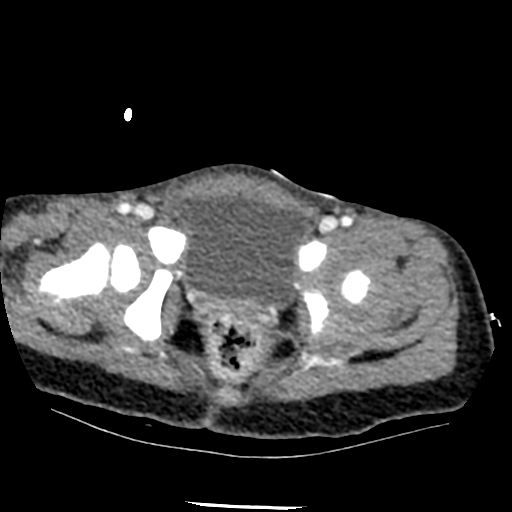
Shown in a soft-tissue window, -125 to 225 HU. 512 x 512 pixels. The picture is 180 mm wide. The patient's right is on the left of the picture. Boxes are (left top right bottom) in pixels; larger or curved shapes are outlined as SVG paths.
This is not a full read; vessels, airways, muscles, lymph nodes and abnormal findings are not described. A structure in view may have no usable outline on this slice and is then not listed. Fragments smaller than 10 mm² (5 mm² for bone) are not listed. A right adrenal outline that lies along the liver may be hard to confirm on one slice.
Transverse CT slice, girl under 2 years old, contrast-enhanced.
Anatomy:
Right femoral head: outline M96 242L103 244L110 255L121 245L132 250L139 269V279L133 287L120 291L106 283L97 293L65 298L39 290L40 282L47 272L75 262Z; 4.4 cm²
Urinary bladder: outline M214 195L242 196L280 204L305 216L307 228L297 246L293 263L295 293L285 306L263 309L248 299L208 295L185 282L188 207L198 198Z; 13.9 cm²
Rectum: outline M223 312L235 314L258 324L266 331L269 338V351L265 359L245 380L238 384H231L217 377L210 368L204 350L202 325L211 316Z; 4.5 cm²
Left femoral head: (340 270 369 304)
Other bones: outline M158 269L167 270L171 274L172 279L161 302L160 334L152 340L143 339L126 324L124 316L127 308L148 288L156 270Z; outline M154 227H163L171 229L183 234L185 237L183 249L178 258L174 262L164 263L160 261L154 254L148 236L150 230Z; (299 241 326 271); (304 292 328 333)
Skin surface: outline M224 163L267 168L310 188L423 220L450 234L473 264L492 328L487 360L467 396L443 413L404 419L349 437L260 440L129 417L70 401L43 388L29 371L1 310L4 304L0 272L1 206L24 194L124 189Z